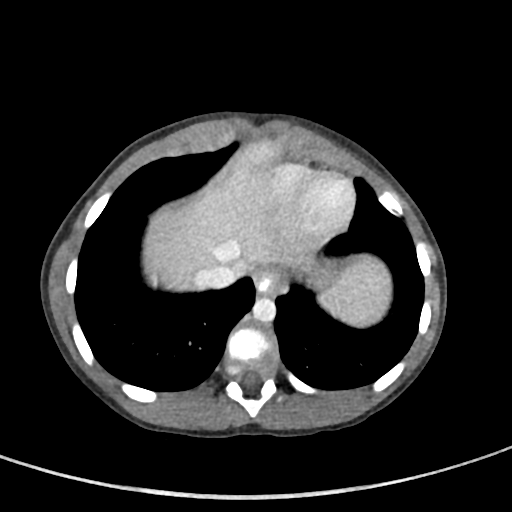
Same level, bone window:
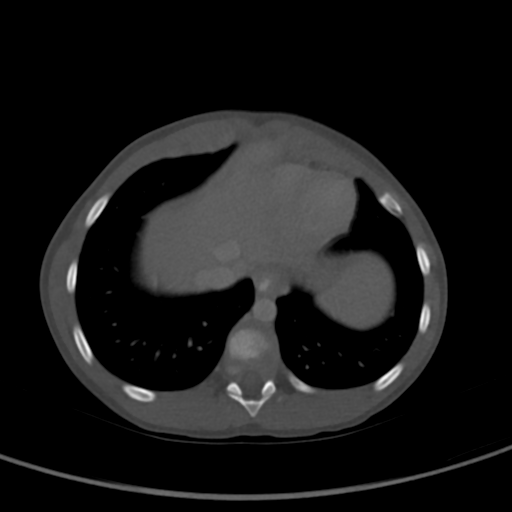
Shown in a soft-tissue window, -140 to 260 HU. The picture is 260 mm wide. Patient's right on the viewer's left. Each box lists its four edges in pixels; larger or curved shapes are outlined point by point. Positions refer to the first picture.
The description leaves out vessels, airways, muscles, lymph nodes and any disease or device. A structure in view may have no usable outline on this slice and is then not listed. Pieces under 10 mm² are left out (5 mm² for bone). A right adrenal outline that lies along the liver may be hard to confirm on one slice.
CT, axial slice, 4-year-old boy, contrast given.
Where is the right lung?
Outline (231, 146) (234, 147) (231, 152) (203, 182) (163, 201) (142, 216) (143, 223) (137, 233) (132, 258) (133, 279) (155, 295) (185, 296) (226, 290) (245, 278) (249, 281) (249, 308) (229, 330) (215, 366) (197, 384) (185, 389) (159, 390) (125, 381) (97, 359) (78, 318) (78, 261) (86, 235) (114, 193) (144, 166) (165, 158) (213, 154).
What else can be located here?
Spinal canal: left=240, top=371, right=263, bottom=396
Left lung: outline (359, 180) (405, 227) (423, 279) (423, 299) (415, 335) (395, 364) (368, 383) (327, 389) (303, 381) (282, 359) (275, 326) (278, 314) (276, 301) (293, 288) (298, 288) (308, 293) (313, 304) (329, 319) (359, 331) (375, 328) (394, 315) (396, 278) (390, 264) (371, 249) (335, 251) (332, 248) (352, 227) (358, 209)
Heart: outline (281, 162) (294, 162) (318, 170) (335, 170) (350, 178) (354, 189) (354, 204) (349, 222) (342, 231) (316, 239) (285, 218) (278, 207) (272, 187) (274, 167)
Esophagus: left=254, top=269, right=281, bottom=294
Liver: outline (261, 137) (275, 138) (284, 146) (282, 157) (271, 169) (271, 192) (282, 217) (316, 242) (312, 263) (302, 269) (279, 263) (260, 263) (222, 287) (176, 291) (154, 286) (148, 280) (143, 265) (144, 243) (153, 215) (165, 206) (184, 203) (197, 195) (239, 150)
Spleen: outline (356, 254) (368, 254) (380, 259) (387, 267) (391, 281) (391, 298) (387, 308) (376, 321) (366, 327) (357, 327) (342, 320) (322, 307) (317, 297) (320, 291) (329, 288) (335, 282) (342, 263)
Stomach: left=298, top=260, right=341, bottom=289
Bones: left=66, top=260, right=76, bottom=293; outline (75, 325) (77, 325) (81, 330) (91, 351) (92, 359) (90, 364) (82, 357) (75, 343) (73, 336) (73, 328); left=85, top=194, right=109, bottom=227; left=122, top=384, right=155, bottom=402; outline (269, 379) (273, 381) (275, 391) (263, 403) (254, 416) (250, 415) (248, 411) (238, 401) (230, 397) (226, 389) (231, 382) (235, 382) (241, 390) (241, 396) (245, 400) (259, 400) (262, 397) (261, 389) (265, 382); left=229, top=329, right=268, bottom=360; left=289, top=375, right=314, bottom=392; left=374, top=363, right=403, bottom=391; left=379, top=192, right=401, bottom=213; left=417, top=243, right=430, bottom=275; left=419, top=302, right=430, bottom=333
Skin surface: outline (233, 110) (293, 114) (327, 126) (362, 146) (411, 197) (441, 253) (446, 284) (445, 315) (431, 355) (402, 393) (371, 416) (349, 427) (297, 437) (223, 438) (190, 437) (141, 427) (111, 409) (84, 385) (67, 364) (48, 326) (40, 292) (42, 264) (57, 229) (82, 194) (122, 150) (140, 137) (191, 116)